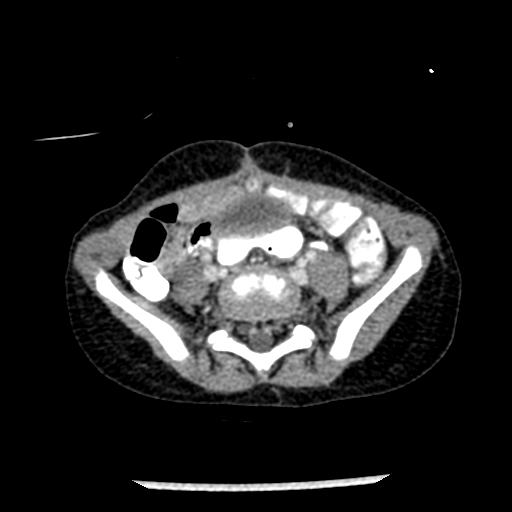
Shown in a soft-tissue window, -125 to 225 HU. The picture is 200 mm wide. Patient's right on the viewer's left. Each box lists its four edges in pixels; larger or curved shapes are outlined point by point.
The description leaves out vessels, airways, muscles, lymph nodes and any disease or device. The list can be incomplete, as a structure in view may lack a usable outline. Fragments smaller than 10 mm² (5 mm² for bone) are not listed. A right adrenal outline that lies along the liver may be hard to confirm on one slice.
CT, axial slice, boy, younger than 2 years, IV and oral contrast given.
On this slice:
| Label | Position |
|---|---|
| Large bowel | outline (124, 255) (127, 255) (141, 266) (152, 263) (155, 264) (158, 272) (167, 280) (169, 286) (166, 295) (162, 299) (159, 301) (151, 301) (132, 287) (123, 273) (122, 258); outline (288, 225) (299, 228) (304, 238) (301, 250) (293, 257) (277, 259) (262, 249) (254, 247) (245, 260) (237, 265) (224, 266) (216, 259) (216, 245) (222, 236) (233, 235) (241, 238) (250, 238); outline (245, 175) (262, 178) (313, 198) (345, 200) (368, 211) (379, 223) (386, 243) (386, 263) (381, 273) (370, 283) (355, 286) (351, 280) (348, 257) (341, 243) (298, 214) (280, 197) (246, 191) (238, 181) |
| Small bowel | outline (227, 182) (240, 184) (244, 192) (213, 217) (212, 227) (219, 236) (214, 253) (206, 248) (195, 251) (174, 267) (169, 279) (160, 273) (154, 262) (140, 264) (128, 254) (127, 245) (132, 230) (150, 208) (166, 201) (191, 198) |
| Bladder | outline (246, 193) (279, 198) (290, 207) (295, 217) (288, 223) (251, 236) (217, 233) (213, 226) (216, 215) (236, 198) |
| Bone | outline (100, 271) (102, 271) (112, 284) (130, 301) (168, 324) (181, 340) (188, 354) (181, 360) (173, 359) (158, 339) (139, 320) (121, 306) (102, 295) (96, 286) (96, 277); outline (298, 325) (305, 326) (311, 330) (314, 336) (311, 340) (311, 344) (308, 347) (294, 349) (284, 353) (267, 369) (257, 369) (248, 359) (232, 351) (216, 350) (208, 341) (211, 334) (218, 330) (224, 330) (229, 338) (242, 344) (252, 352) (261, 354) (271, 351) (288, 340) (293, 335) (294, 328); left=232, top=274, right=284, bottom=298; outline (409, 247) (415, 248) (418, 251) (421, 266) (373, 309) (357, 331) (347, 356) (336, 359) (330, 351) (336, 339) (338, 328) (344, 318) (375, 295) (387, 283) (395, 273) |
| Body surface (skin) | outline (212, 139) (230, 140) (244, 146) (286, 141) (321, 148) (352, 162) (426, 208) (442, 226) (461, 275) (455, 332) (441, 359) (425, 374) (398, 389) (304, 407) (166, 401) (131, 391) (100, 373) (78, 345) (70, 325) (65, 274) (72, 238) (90, 217) (122, 199) (160, 158) (186, 144) |